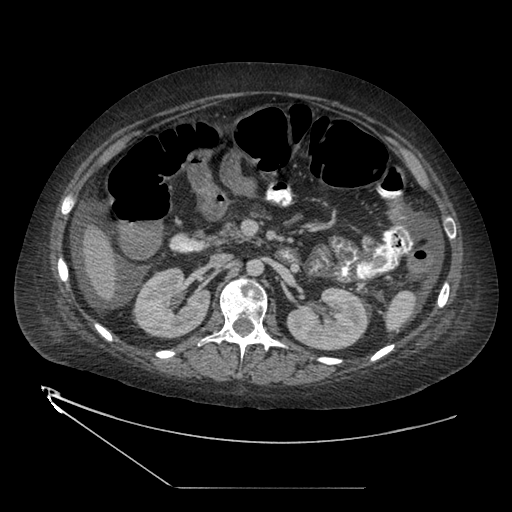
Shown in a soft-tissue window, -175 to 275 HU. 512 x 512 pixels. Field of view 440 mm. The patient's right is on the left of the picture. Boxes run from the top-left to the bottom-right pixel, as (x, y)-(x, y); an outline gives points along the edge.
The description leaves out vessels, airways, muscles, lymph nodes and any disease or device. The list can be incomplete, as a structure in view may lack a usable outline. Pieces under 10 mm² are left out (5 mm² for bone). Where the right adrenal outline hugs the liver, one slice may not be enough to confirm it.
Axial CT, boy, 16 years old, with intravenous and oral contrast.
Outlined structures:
Liver at (83, 223)-(115, 301); area 13.3 cm². The large bowel is at outline (185, 120) (209, 122) (221, 131) (222, 140) (216, 147) (201, 148) (192, 153) (170, 177) (171, 207) (163, 222) (159, 246) (150, 256) (134, 259) (122, 253) (118, 246) (116, 224) (105, 190) (106, 174) (136, 140); outline (272, 102) (306, 102) (317, 115) (340, 115) (353, 120) (387, 147) (390, 156) (388, 167) (367, 187) (349, 190) (326, 187) (308, 171) (304, 138) (282, 171) (273, 175) (257, 172) (235, 146) (231, 126) (246, 111); (407, 244)-(434, 273); area 134.9 cm². Right kidney at outline (168, 268) (178, 268) (183, 274) (182, 283) (167, 300) (166, 307) (170, 312) (179, 311) (192, 295) (202, 290) (207, 290) (210, 295) (207, 310) (200, 323) (190, 331) (174, 338) (157, 337) (146, 333) (138, 324) (135, 315) (135, 301) (141, 288) (153, 275); area 24.7 cm². Duodenum at (168, 233)-(211, 253); (274, 245)-(299, 263); area 7.7 cm². The small bowel is at outline (208, 149) (212, 149) (215, 153) (208, 164) (211, 176) (229, 199) (229, 206) (226, 211) (221, 217) (213, 222) (209, 222) (203, 217) (185, 172) (185, 167) (190, 159) (199, 152); outline (230, 149) (233, 149) (239, 154) (241, 159) (241, 171) (246, 176) (253, 178) (256, 181) (257, 188) (260, 191) (270, 180) (282, 178) (290, 183) (293, 190) (294, 201) (289, 205) (277, 205) (263, 199) (243, 197) (228, 190) (221, 182) (218, 172) (222, 156); outline (395, 164) (404, 171) (406, 177) (403, 200) (413, 238) (400, 265) (385, 275) (358, 283) (307, 277) (302, 271) (302, 265) (316, 242) (327, 244) (332, 235) (356, 245) (364, 234) (370, 234) (377, 240) (380, 238) (388, 224) (385, 207) (375, 188); area 70.6 cm². Vertebral canal at (232, 317)-(253, 336). Left kidney at outline (330, 287) (348, 290) (360, 300) (367, 313) (367, 326) (362, 335) (346, 347) (319, 349) (299, 341) (292, 335) (287, 327) (287, 316) (291, 310) (305, 306) (316, 315) (320, 322) (331, 319) (334, 314) (333, 309) (320, 300) (322, 291); area 25.0 cm². Spleen at (386, 290)-(414, 331); area 6.1 cm². Bone: (57, 258)-(68, 281); (61, 196)-(73, 213); outline (95, 324) (98, 324) (106, 329) (112, 337) (111, 340) (106, 339) (96, 329); (156, 350)-(174, 359); outline (240, 278) (254, 281) (265, 292) (267, 306) (261, 321) (262, 326) (272, 339) (282, 343) (285, 347) (271, 345) (265, 349) (262, 343) (248, 344) (241, 356) (239, 345) (225, 339) (218, 343) (216, 341) (207, 341) (198, 345) (203, 338) (211, 336) (223, 327) (225, 318) (220, 307) (220, 295) (230, 282) with a hole (240, 315) (247, 316) (254, 325) (252, 332) (243, 338) (232, 327) (233, 322); (318, 357)-(341, 364); outline (392, 344) (393, 348) (386, 354) (376, 360) (373, 361) (371, 359) (371, 357) (377, 351); (437, 283)-(449, 306); (443, 218)-(455, 238). Body surface (skin) at outline (219, 62) (280, 62) (343, 72) (386, 91) (428, 128) (477, 205) (497, 274) (499, 298) (495, 322) (485, 345) (470, 363) (413, 395) (379, 405) (358, 409) (258, 409) (203, 405) (141, 391) (108, 377) (54, 363) (28, 342) (16, 317) (14, 278) (32, 212) (58, 162) (104, 111) (133, 90) (172, 72).